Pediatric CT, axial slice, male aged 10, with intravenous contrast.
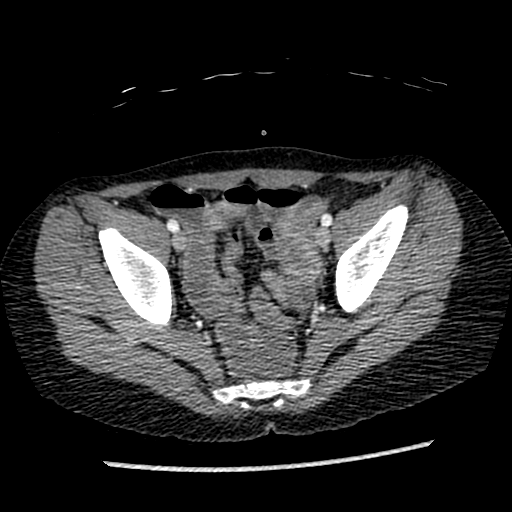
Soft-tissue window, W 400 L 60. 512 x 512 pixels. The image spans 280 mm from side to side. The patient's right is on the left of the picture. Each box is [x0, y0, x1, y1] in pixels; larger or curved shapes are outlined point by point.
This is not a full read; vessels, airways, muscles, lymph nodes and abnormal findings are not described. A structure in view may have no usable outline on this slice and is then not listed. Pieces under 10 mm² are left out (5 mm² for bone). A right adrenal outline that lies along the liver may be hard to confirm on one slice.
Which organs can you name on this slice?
Small bowel, rectum and large bowel.
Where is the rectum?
Outline 223,318 249,321 275,337 294,342 297,348 292,374 289,377 258,379 233,376 226,368 214,332 214,325.
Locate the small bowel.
Outline 162,183 212,191 250,184 274,189 296,188 322,196 327,201 313,225 313,239 325,260 326,276 323,289 311,310 296,313 275,300 260,273 276,264 263,256 245,231 230,225 216,235 214,256 225,287 228,311 210,320 199,314 187,302 181,286 181,266 188,242 183,226 173,217 152,213 143,203 144,194.
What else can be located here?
- Large bowel: outline 231,227 237,229 242,235 241,271 245,294 247,295 255,285 261,284 274,302 295,319 297,327 294,330 280,332 270,329 259,323 248,307 242,315 237,315 231,310 228,285 220,254 223,235
- Bone: outline 108,228 117,230 131,243 158,260 166,269 172,303 170,316 165,324 156,325 147,322 129,305 118,289 98,237 100,231; outline 303,380 308,380 309,386 304,393 296,395 282,392 276,393 269,397 261,398 240,395 236,396 229,402 224,403 218,399 213,393 215,390 240,385 245,386 252,382 299,382; outline 397,206 406,208 407,219 395,252 382,277 366,299 353,311 346,311 340,305 336,294 335,275 339,258 388,210
- Body surface (skin): outline 264,146 305,148 351,158 404,154 422,156 442,167 480,197 510,236 511,243 510,298 483,369 468,382 431,401 380,415 343,431 307,437 270,435 235,445 198,445 146,436 77,415 48,399 34,383 22,359 1,298 1,252 23,220 54,189 74,178 119,174 202,152